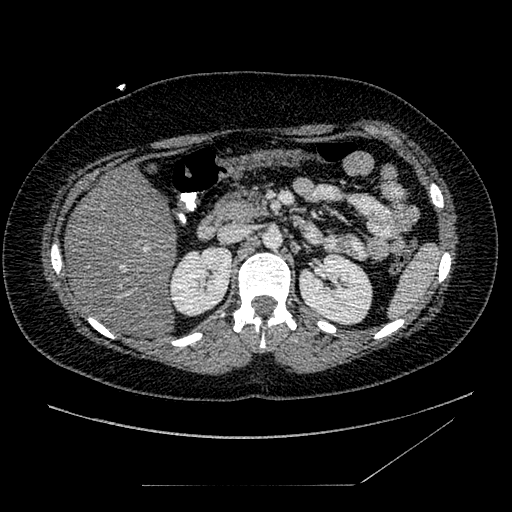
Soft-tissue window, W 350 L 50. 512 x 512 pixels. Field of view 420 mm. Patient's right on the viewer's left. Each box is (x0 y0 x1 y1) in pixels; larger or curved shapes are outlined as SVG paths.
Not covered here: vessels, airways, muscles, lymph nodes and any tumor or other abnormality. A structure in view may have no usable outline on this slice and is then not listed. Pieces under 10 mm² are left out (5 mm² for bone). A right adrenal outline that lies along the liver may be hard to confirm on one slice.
Pediatric CT, axial slice, male, 16 years old, with intravenous and oral contrast.
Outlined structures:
- Spinal canal: (251 296 275 315)
- Liver: outline M123 164L136 166L166 203L173 223L174 252L166 291L174 327L171 333L162 337L140 338L113 332L83 307L68 279L64 242L69 218L94 184L104 174Z; 100.3 cm²
- Gallbladder: (145 162 158 173)
- Spleen: outline M426 242H432L438 247V260L433 278L418 302L401 317L392 319L387 315V311L400 277L414 255Z; 13.9 cm²
- Duodenum: outline M236 194L254 195L262 204L264 210L271 213V215H261L234 221H225L216 228L213 236L210 239H200L197 236V231L202 221L219 203Z; 10.5 cm²
- Small intestine: outline M359 151L370 154L376 166L390 164L397 172L399 182L407 188L409 199L420 209L411 229L395 243L389 256L379 262L371 259L358 261L344 252L325 251L321 245L304 240L296 225V220L302 216L324 234L353 233L360 240L368 237L363 222L349 205L341 202L309 203L299 197L292 186L294 178L304 176L345 192H367L389 206L376 174L354 176L345 170L344 162Z; 46.5 cm²
- Large intestine: outline M338 140H354L359 146L336 163L243 169L222 179L201 197L186 227L173 215L170 169L173 162L184 153L206 144L212 145L221 155L247 150L315 146L321 142Z; outline M412 237L417 240L416 248L402 270L398 274L393 275L389 271V267L394 253L398 246L405 239Z; 41.3 cm²
- Right kidney: outline M212 246L225 247L231 253L229 280L225 294L218 303L203 313L182 314L174 306L170 293L174 270L187 253L200 252Z; 22.2 cm²
- Left kidney: outline M328 254H338L356 264L369 281L371 286L369 308L358 322L332 321L314 311L302 298L299 288L300 271L316 267Z; 25.6 cm²
- Bones: (52 246 61 270); outline M90 319H93L102 325L111 335L107 336L98 331L91 324Z; outline M195 333L200 334V337L197 340L186 345L174 344V341Z; outline M257 254L278 256L289 270V288L285 307L295 324L292 329L285 322L269 323V320L274 316L278 303L268 294L256 295L251 300L253 314L260 320V323L257 326L253 323H245L238 331L234 329V315L242 304L239 282L240 269L249 258Z; (261 341 264 346); (319 322 334 332); outline M396 320L402 321V324L398 328L382 337L377 336L378 332L382 328Z; (430 185 443 206); (439 254 450 279)
- Skin surface: outline M235 70L287 75L325 74L373 84L414 106L444 130L465 153L481 178L493 208L497 228V265L491 291L480 316L459 344L442 359L391 383L346 395L304 401L240 399L224 403H188L126 393L71 373L44 356L24 336L10 308L1 277V240L14 199L39 158L76 121L122 90H135L186 74Z